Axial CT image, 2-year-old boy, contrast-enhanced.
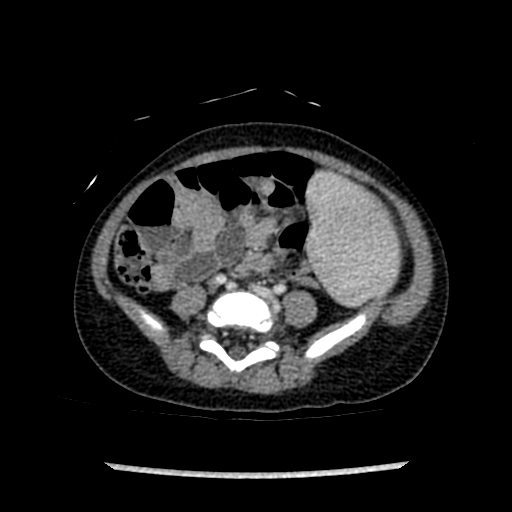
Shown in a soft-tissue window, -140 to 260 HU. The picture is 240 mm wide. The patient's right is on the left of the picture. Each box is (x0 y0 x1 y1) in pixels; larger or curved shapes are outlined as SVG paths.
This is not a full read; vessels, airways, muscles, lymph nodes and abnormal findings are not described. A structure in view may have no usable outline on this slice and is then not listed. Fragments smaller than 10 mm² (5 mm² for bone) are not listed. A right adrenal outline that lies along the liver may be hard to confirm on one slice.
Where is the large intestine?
At (113 220 152 294); (276 221 319 289).
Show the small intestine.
Outline M268 149L292 151L315 164L305 184L303 218L281 223L267 242L266 248L272 256L271 267L258 275L227 267L201 279L155 291L152 254L142 232L128 217L134 199L150 183L172 170Z.
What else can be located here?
- Spleen: outline M320 170L334 172L355 182L368 191L389 215L399 241L400 263L395 283L387 294L357 306H348L336 300L318 279L306 248L312 226L306 192L312 176Z
- Bones: (144 314 159 327); outline M203 340L214 341L234 361L242 360L251 352L261 347H266V343L270 341L275 343L278 346V349L274 351L275 355L273 357L269 359L259 360L246 366L240 371H237L234 369L231 370L215 353L201 348L200 343Z; (208 293 271 331); outline M360 315L364 317V322L359 329L344 337L320 355L315 357L307 356L306 352L317 340L346 325Z
- Skin surface: outline M238 122L294 123L335 134L391 168L426 210L438 233L447 262V312L437 344L426 364L400 389L366 403L283 413L197 410L150 399L122 387L109 378L87 353L76 328L73 298L78 260L95 220L124 186L169 147L206 128Z